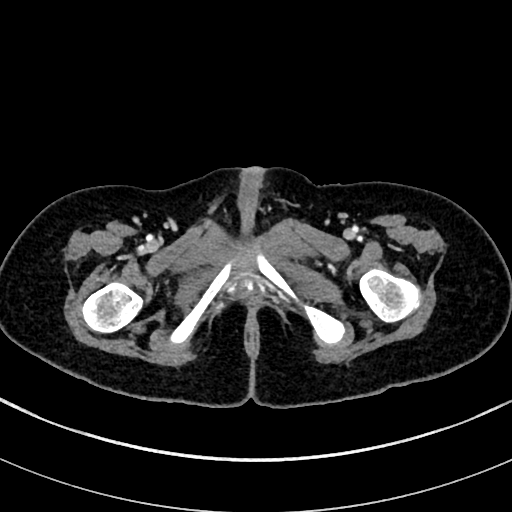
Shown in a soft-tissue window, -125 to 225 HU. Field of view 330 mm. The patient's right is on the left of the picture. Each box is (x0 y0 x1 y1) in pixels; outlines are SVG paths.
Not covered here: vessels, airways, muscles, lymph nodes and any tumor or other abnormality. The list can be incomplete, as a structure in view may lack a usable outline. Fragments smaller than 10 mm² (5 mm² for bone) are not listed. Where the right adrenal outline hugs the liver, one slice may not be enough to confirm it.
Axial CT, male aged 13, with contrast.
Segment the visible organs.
Right proximal femur at (83 284 142 331). The left proximal femur is at (360 270 419 321). Other bones: outline M228 264L229 272L227 278L207 304L193 326L192 330L184 340L180 342L172 341L171 337L174 331L197 305L215 278Z; outline M258 256H262L279 274L292 291L294 297L273 282L260 270L258 264Z; outline M306 306L315 308L337 320L343 326L344 329L342 336L336 342L328 343L324 341L316 332L306 312Z. Skin surface: outline M249 166L283 167L323 184H404L434 192L456 203L481 225L510 266V324L482 355L441 377L370 397L294 409H276L253 402L233 407H196L126 397L59 371L1 333V258L26 226L52 202L71 192L94 186L121 184L159 190L214 170Z.